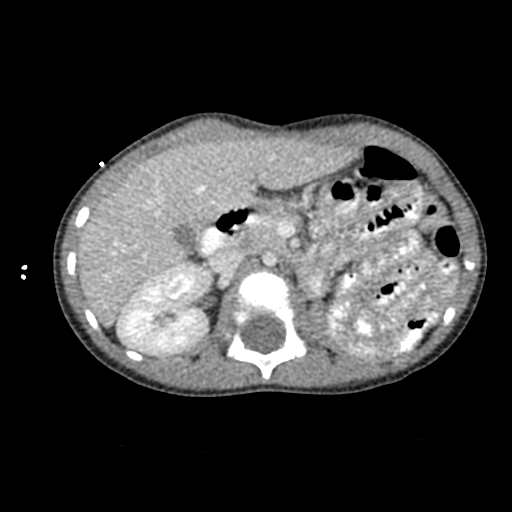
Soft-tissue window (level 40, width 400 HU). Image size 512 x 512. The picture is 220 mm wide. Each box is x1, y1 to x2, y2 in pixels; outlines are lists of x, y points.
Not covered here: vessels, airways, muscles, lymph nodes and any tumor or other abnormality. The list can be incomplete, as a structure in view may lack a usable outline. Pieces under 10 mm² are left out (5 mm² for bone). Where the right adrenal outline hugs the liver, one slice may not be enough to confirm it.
CT, axial slice, girl aged 4, with intravenous and oral contrast.
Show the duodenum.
Outline [243, 201, 256, 202, 265, 211, 265, 215, 260, 221, 246, 228, 251, 236, 263, 242, 263, 249, 258, 253, 244, 253, 228, 246, 209, 255, 200, 256, 197, 253, 196, 246, 204, 227, 222, 212]; outline [295, 251, 303, 252, 310, 255, 325, 274, 328, 285, 327, 289, 321, 296, 316, 298, 310, 298, 305, 294, 288, 257, 291, 253].
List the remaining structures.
Spinal canal: x1=244 y1=316 x2=281 y2=350
Liver: outline [256, 138, 348, 145, 358, 148, 358, 153, 344, 166, 312, 181, 275, 189, 261, 186, 251, 196, 211, 216, 200, 227, 186, 220, 177, 221, 169, 236, 186, 257, 142, 280, 122, 302, 110, 326, 105, 327, 90, 307, 78, 274, 82, 233, 99, 201, 142, 161, 158, 152, 200, 142]
Gallbladder: x1=171 y1=223 x2=197 y2=252
Pancreas: outline [277, 211, 293, 214, 299, 219, 299, 221, 296, 224, 293, 224, 286, 219, 277, 224, 275, 229, 276, 233, 286, 242, 286, 247, 283, 250, 274, 249, 264, 239, 253, 234, 250, 231, 251, 226, 256, 226, 270, 214]
Small intestine: outline [339, 174, 348, 175, 366, 186, 404, 182, 421, 184, 424, 199, 413, 228, 438, 259, 460, 264, 455, 292, 440, 318, 422, 335, 418, 344, 397, 356, 371, 363, 353, 359, 329, 336, 328, 310, 334, 296, 335, 281, 312, 249, 312, 229, 299, 204, 305, 184]
Large intestine: x1=308 y1=300 x2=327 y2=330; x1=354 y1=144 x2=419 y2=182; x1=419 y1=195 x2=462 y2=259
Right kidney: outline [186, 261, 205, 268, 212, 277, 208, 291, 189, 304, 200, 309, 208, 321, 208, 331, 202, 343, 189, 352, 161, 357, 126, 346, 118, 337, 115, 323, 128, 300, 153, 276]
Skeleton: x1=67 y1=252 x2=75 y2=274; x1=75 y1=207 x2=88 y2=226; x1=86 y1=310 x2=97 y2=328; x1=130 y1=353 x2=139 y2=359; outline [258, 272, 272, 274, 284, 282, 287, 288, 287, 306, 292, 313, 293, 329, 305, 349, 303, 355, 295, 356, 275, 365, 267, 378, 262, 375, 262, 371, 254, 363, 238, 360, 228, 354, 236, 335, 245, 349, 264, 355, 282, 348, 286, 340, 285, 322, 274, 311, 262, 305, 257, 307, 240, 301, 239, 289, 243, 280]; x1=444 y1=308 x2=454 y2=323; x1=466 y1=262 x2=472 y2=268
Outer skin contour: outline [206, 112, 229, 113, 274, 123, 335, 113, 359, 113, 395, 124, 432, 148, 471, 199, 479, 216, 486, 247, 481, 292, 471, 317, 455, 341, 434, 361, 397, 381, 364, 391, 331, 395, 283, 392, 211, 397, 177, 395, 135, 383, 99, 361, 72, 330, 56, 294, 53, 249, 63, 214, 88, 178, 119, 151, 170, 121]